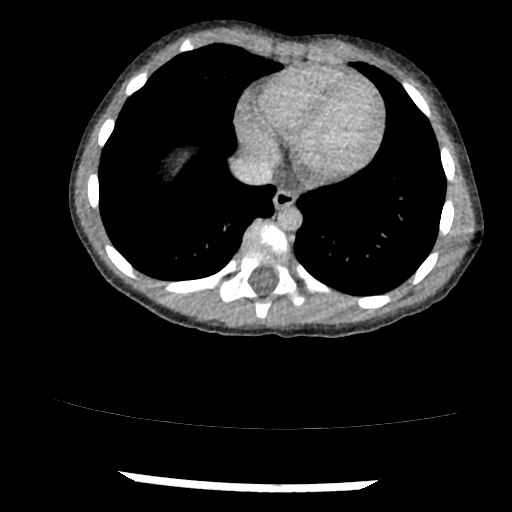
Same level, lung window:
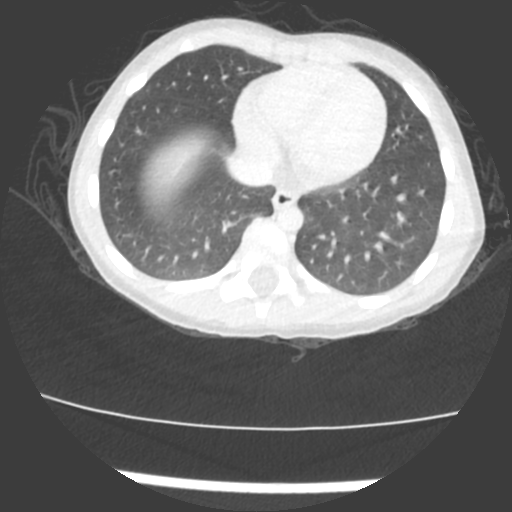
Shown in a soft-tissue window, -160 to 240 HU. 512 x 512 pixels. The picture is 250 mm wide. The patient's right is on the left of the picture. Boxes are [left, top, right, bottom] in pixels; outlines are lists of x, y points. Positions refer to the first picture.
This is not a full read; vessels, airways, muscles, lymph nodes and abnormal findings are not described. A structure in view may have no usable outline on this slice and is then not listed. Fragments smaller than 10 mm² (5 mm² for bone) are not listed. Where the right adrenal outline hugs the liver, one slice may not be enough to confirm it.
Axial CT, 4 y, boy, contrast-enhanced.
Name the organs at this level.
Spinal canal, right lung, left lung, heart and esophagus.
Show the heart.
Outline 298,64 335,65 358,72 379,92 385,112 383,131 369,162 347,177 310,188 284,185 272,176 266,163 246,161 236,154 239,139 234,116 242,94 263,78; about 35.1 cm² on this slice.
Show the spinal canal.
At [249, 265, 278, 295].
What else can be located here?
Right lung: outline 211,44 235,46 249,55 249,82 239,94 231,118 234,148 225,156 230,176 249,188 249,223 241,235 239,246 219,270 192,279 160,279 137,269 108,235 100,213 100,159 126,101 174,57 with a hole 194,138 201,140 204,147 185,179 168,192 158,193 150,181 153,161 167,147; about 60.7 cm² on this slice
Left lung: [262, 60, 281, 74]; outline 356,63 379,69 402,87 429,122 445,176 445,196 437,234 426,257 399,284 370,295 345,293 321,281 298,260 294,252 296,234 304,221 297,205 298,199 313,190 343,182 365,168 374,159 384,138 384,98 375,84 354,65; about 46.3 cm² on this slice
Esophagus: [273, 190, 294, 209]
Skeleton: [87, 175, 98, 206]; [98, 119, 113, 145]; [106, 246, 134, 277]; [126, 73, 146, 94]; outline 233,260 235,262 235,269 222,275 213,287 208,287 186,293 177,293 167,289 167,287 171,283 198,280 212,276 222,270; [181, 40, 192, 50]; outline 251,254 259,254 261,256 257,265 251,271 247,279 247,282 255,295 242,296 229,301 223,300 220,295 220,288 222,284 224,282 231,280 241,271 242,260 246,256 250,257; [256, 303, 269, 317]; [260, 225, 286, 252]; [274, 266, 295, 294]; [293, 295, 303, 305]; [297, 266, 328, 291]; [358, 296, 389, 308]; [404, 83, 429, 115]; [413, 253, 437, 283]; [440, 201, 454, 234]; [441, 148, 454, 179]
Outer skin contour: outline 211,20 250,22 287,34 341,34 363,38 399,53 430,79 445,101 463,141 483,221 481,240 475,254 458,281 441,299 378,329 346,336 223,335 168,321 123,294 102,275 82,243 70,212 70,177 83,134 114,83 142,52 175,30